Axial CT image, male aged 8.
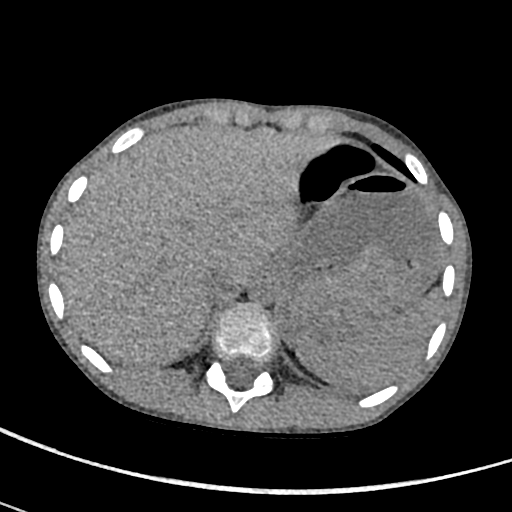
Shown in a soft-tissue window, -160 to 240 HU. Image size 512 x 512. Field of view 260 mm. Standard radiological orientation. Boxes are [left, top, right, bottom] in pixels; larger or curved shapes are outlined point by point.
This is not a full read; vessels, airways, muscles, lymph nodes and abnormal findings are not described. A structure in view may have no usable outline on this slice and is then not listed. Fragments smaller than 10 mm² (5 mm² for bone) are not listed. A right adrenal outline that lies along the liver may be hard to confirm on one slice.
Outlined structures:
Liver at outline 186,125 230,125 266,133 337,137 343,141 319,149 299,166 293,181 293,234 257,276 221,295 199,339 185,357 161,367 115,363 81,337 66,310 59,283 66,227 84,190 104,165 158,130. Spinal canal at [225, 356, 256, 387]. The stomach is at outline 372,173 399,176 424,197 439,231 441,271 411,305 375,327 331,340 288,344 278,329 274,313 273,261 349,181. Spleen: outline 434,288 441,293 441,307 425,346 410,367 375,389 338,389 312,374 295,355 295,349 301,346 335,344 376,330 406,313. The large intestine is at outline 345,142 357,143 368,148 377,158 377,169 348,179 300,229 295,189 300,169 319,151. Left lung: outline 373,145 381,147 400,160 408,170 410,174 409,176 405,175 382,158 372,148. Bones: [49, 284, 63, 317]; [50, 225, 63, 253]; [68, 177, 86, 201]; [81, 346, 111, 371]; outline 136,128 142,132 140,138 125,149 118,152 114,152 112,148 116,141 126,132; outline 214,363 219,364 225,378 224,381 226,385 229,389 235,392 244,392 253,388 254,381 264,372 266,372 271,379 271,389 267,393 253,396 247,399 236,411 233,411 228,399 220,391 215,389 208,383 207,372; [360, 386, 396, 407]; [406, 155, 426, 183]; [427, 324, 445, 357]; [438, 212, 453, 243]; [443, 266, 454, 295]. Skin surface at outline 201,98 273,105 335,106 375,116 399,130 420,150 459,206 467,226 472,256 469,292 461,323 447,354 430,379 382,420 352,431 296,438 214,429 154,417 107,396 76,366 54,337 40,303 36,248 42,214 55,187 72,166 124,122 163,104.